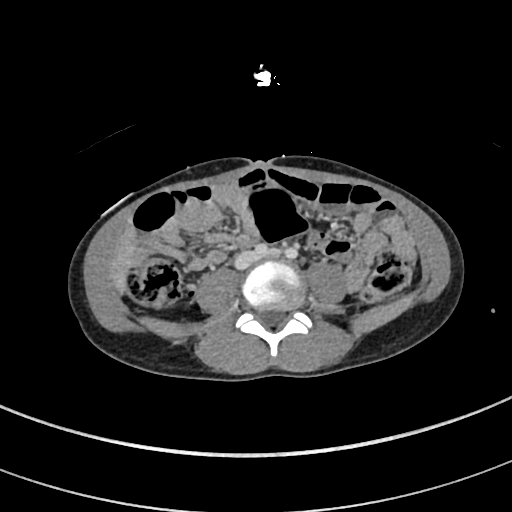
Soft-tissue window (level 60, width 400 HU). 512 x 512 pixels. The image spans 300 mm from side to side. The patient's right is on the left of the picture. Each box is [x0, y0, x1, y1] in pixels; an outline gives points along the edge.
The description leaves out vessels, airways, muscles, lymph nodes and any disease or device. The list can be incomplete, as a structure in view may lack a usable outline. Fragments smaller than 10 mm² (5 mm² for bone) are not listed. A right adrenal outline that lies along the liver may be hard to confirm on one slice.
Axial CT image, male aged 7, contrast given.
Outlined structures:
[{"structure": "liver", "location": ["outline 128,225 131,227 133,231 134,245 125,268 123,292 121,293 116,287 113,279 113,259 118,240 122,232"]},
{"structure": "small intestine", "location": ["outline 260,166 276,168 307,180 357,183 374,188 397,206 405,229 414,239 415,263 393,247 382,247 375,254 361,287 349,293 344,272 348,266 359,262 355,249 364,234 354,230 352,225 360,211 339,215 313,211 279,185 253,189 246,196 247,211 258,235 252,246 244,249 228,241 204,241 206,236 214,233 237,237 242,232 240,217 228,206 221,212 222,218 205,231 178,230 184,242 178,249 187,254 184,263 167,254 131,261 136,243 132,216 149,195 162,190 221,184", "outline 212,250 218,250 225,253 227,256 220,263 210,262 203,268 198,270 188,269 187,266 192,259 204,258"]},
{"structure": "large intestine", "location": ["outline 149,258 164,258 178,266 183,294 173,305 155,308 146,307 134,302 128,296 125,288 125,277 128,267 135,262", "outline 268,187 278,187 288,192 298,211 312,228 334,238 350,241 357,263 343,263 317,249 310,248 307,245 308,235 306,233 275,244 266,243 254,223 248,206 248,195 255,190", "outline 386,248 391,248 401,253 411,261 413,271 411,279 404,287 383,299 375,302 364,301 360,297 360,290 370,276 376,264 379,252"]},
{"structure": "bones", "location": ["outline 298,312 308,317 311,322 311,326 307,328 306,333 291,333 284,336 277,343 277,352 274,356 271,354 270,345 266,340 258,335 242,331 239,327 236,326 236,322 238,319 243,314 249,313 252,315 252,318 267,332 275,334 281,331 290,320 294,319 294,314", "outline 266,262 276,263 288,267 295,275 295,279 293,283 289,283 284,278 279,276 271,280 267,287 270,291 273,291 276,294 275,298 273,300 264,301 255,305 252,304 245,296 243,286 250,273 255,268"]},
{"structure": "skin surface", "location": ["outline 288,155 326,158 352,166 412,194 447,223 461,249 463,284 454,309 433,333 396,355 366,365 312,377 272,376 242,381 190,379 151,373 114,359 89,340 70,304 68,273 79,242 107,209 124,197 201,162 227,157 266,162"]}]